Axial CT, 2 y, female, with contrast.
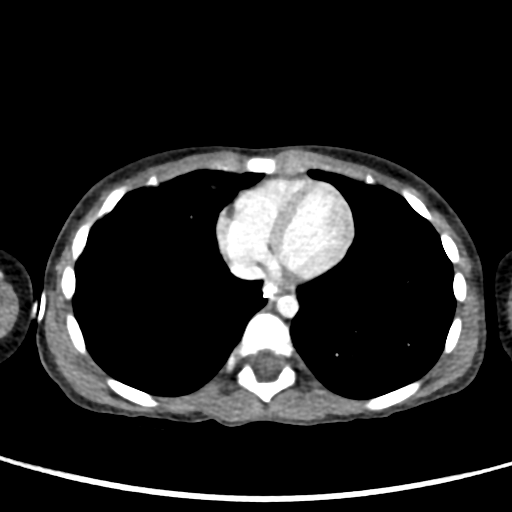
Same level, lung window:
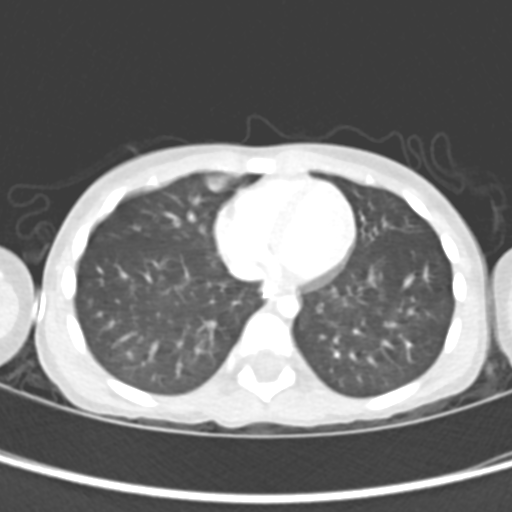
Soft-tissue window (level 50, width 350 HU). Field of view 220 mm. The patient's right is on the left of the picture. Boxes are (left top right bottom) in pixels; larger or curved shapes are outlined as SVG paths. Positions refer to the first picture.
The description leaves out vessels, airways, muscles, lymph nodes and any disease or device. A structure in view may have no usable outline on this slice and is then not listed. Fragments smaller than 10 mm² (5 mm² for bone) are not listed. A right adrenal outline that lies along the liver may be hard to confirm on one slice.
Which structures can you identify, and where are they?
Right lung: outline M193 172L259 175L254 183L240 187L222 205L213 224V235L217 253L230 274L238 280L260 283L259 291L264 303L245 322L237 342L221 366L204 383L186 393L159 395L117 379L93 357L74 310L76 264L84 253L92 229L125 196L159 188Z with a hole M218 177L224 179L222 186L211 190L207 182Z. Heart: outline M280 179L313 180L334 188L351 214V240L334 265L307 279L292 283L272 278L239 277L230 270L222 255L217 233L218 217L241 192Z. The vertebral canal is at outline M264 352H269L272 354L278 360L280 365L278 374L271 379H261L256 374L255 371V361L257 357Z. Esophagus: (263 282 277 297). Bone at (61 267 74 297); (67 316 84 352); (72 225 88 258); (98 189 123 215); outline M109 380L119 382L145 393L155 402V404L152 406H145L122 396L110 386L108 383Z; outline M247 366L250 368L255 380L258 383H269L276 381L284 368L286 367H288L293 372L294 378L291 384L276 392L268 401H265L239 382V374Z; outline M259 314H270L276 317L285 326L287 329L288 343L291 348L289 354L277 353L268 347L258 349L254 353H248L245 355L240 352L246 329L251 320Z; (247 158 274 173); outline M415 383L418 385L415 391L401 401L378 409L371 408L368 406V404L376 398Z; (404 192 430 218); (442 234 458 262); (446 319 461 352); (453 273 466 300). Body surface (skin): outline M288 145L348 148L393 162L421 178L446 201L486 261L493 263L510 254V354L492 350L467 385L440 399L386 416L310 426L280 423L230 426L99 413L72 401L53 381L31 348L24 347L1 360V251L28 269L39 270L82 197L103 177L139 158L188 147L266 148Z.